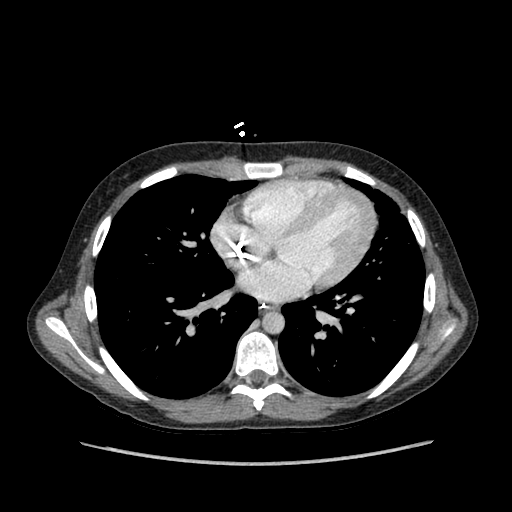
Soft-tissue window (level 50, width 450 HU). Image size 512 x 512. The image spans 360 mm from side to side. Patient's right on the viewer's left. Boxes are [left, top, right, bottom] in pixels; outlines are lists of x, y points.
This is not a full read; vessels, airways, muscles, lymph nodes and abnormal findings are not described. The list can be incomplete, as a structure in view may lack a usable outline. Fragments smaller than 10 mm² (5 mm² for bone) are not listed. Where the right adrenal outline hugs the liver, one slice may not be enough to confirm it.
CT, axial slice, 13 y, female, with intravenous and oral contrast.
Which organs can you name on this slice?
Spinal canal, right lung, left lung, heart, esophagus and right breast.
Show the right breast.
Outline 138,161 150,162 153,165 119,190 107,196 105,193 105,187 109,178 120,168 132,162; 3.9 cm².
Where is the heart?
Outline 306,176 339,180 369,199 376,215 369,247 348,274 318,293 290,300 254,295 238,281 215,249 210,237 212,226 231,201 252,188 274,180; 77.0 cm².
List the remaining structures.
- Spinal canal: outline 254,370 261,370 265,374 265,381 259,386 252,385 249,380 249,375
- Right lung: outline 184,174 220,178 228,182 253,180 255,185 228,198 207,235 213,249 232,274 232,285 191,307 175,308 173,312 187,321 185,333 190,337 196,333 195,318 206,310 221,308 238,294 255,299 257,315 237,340 231,367 224,378 203,393 175,399 155,395 138,386 108,351 100,334 94,271 112,220 123,205 138,191 with a hole 182,239 192,239 197,245 187,248 180,243; 124.4 cm²
- Left lung: outline 352,181 366,184 388,197 409,225 425,273 421,317 411,342 378,382 357,393 326,395 303,385 286,368 278,347 286,326 282,307 305,301 339,284 359,265 372,246 381,216 375,202 with a hole 344,292 349,296 354,293 364,296 354,304 356,311 350,317 343,308 333,308 335,302 331,298 with a hole 315,304 342,318 342,334 334,327 326,327 328,334 324,340 312,337 321,326 313,314 312,306 with a hole 312,341 316,348 312,358 309,355; 77.4 cm²
- Esophagus: [258, 301, 271, 313]
- Bones: outline 49,318 56,318 64,324 81,352 88,359 103,369 101,373 95,370 78,353 77,350 67,339 57,334 49,327 46,323 46,320; outline 87,287 93,290 95,296 96,314 91,320 86,315 84,305 84,292; outline 107,217 109,217 109,227 101,247 94,254 92,252 92,248 96,232 100,224; outline 100,349 106,351 137,390 146,397 146,399 136,397 130,393 113,376 102,359; outline 173,167 175,168 176,172 172,176 156,181 145,187 141,186 142,182 146,178 155,173; outline 273,383 277,383 288,394 287,395 278,392 273,392 267,395 262,400 264,403 261,409 259,410 254,406 254,400 249,396 240,393 232,393 232,390 238,385 244,385 252,389 259,389 264,388; outline 252,332 259,332 265,335 273,345 277,364 277,372 275,374 271,375 262,369 257,368 243,376 240,376 236,372 237,349 239,343 245,335; outline 248,163 278,163 281,166 281,173 274,177 251,178 247,175 244,167; outline 348,167 365,174 370,177 374,182 370,184 359,179 347,176 345,174; outline 414,344 417,346 416,351 412,360 403,372 392,384 381,393 376,396 369,397 369,395 379,386 409,348; outline 409,210 416,215 423,228 425,236 425,242 423,245 420,244 412,229 408,219; outline 431,274 435,282 435,301 434,306 429,311 424,305 424,290 426,280 428,276
- Skin surface: outline 232,140 241,143 312,141 354,146 389,161 425,193 451,238 477,308 477,325 468,347 435,383 387,411 334,427 167,429 138,421 108,407 63,376 37,352 28,335 28,314 52,276 82,207 100,182 127,160 160,146